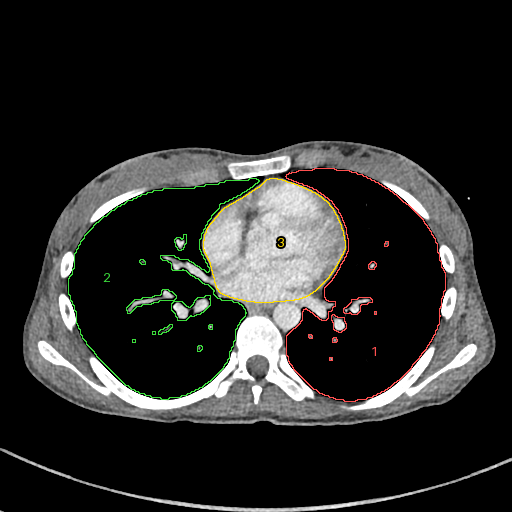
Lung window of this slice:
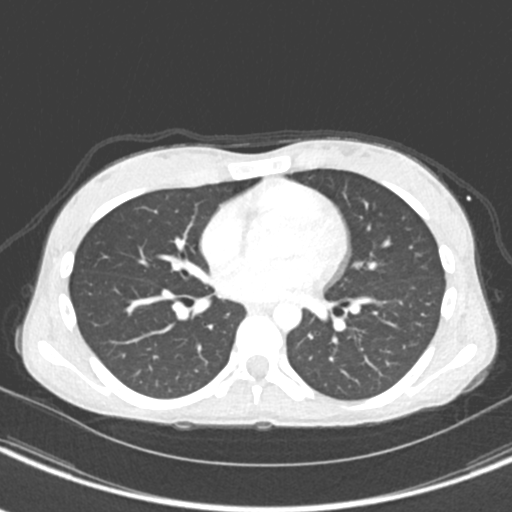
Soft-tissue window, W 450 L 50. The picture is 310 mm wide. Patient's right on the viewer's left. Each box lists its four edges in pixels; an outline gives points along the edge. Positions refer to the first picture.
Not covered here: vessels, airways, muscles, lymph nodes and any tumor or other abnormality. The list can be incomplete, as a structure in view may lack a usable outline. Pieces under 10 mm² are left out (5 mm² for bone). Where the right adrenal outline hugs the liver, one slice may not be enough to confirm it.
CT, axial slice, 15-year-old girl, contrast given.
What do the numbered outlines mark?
1: left lung
2: right lung
3: heart
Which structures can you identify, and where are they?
Right breast: outline (183, 153) (205, 154) (212, 159) (193, 171) (139, 185) (108, 198) (77, 227) (60, 248) (54, 247) (54, 233) (61, 216) (77, 194) (98, 176) (135, 158)
Right lung: outline (249, 178) (259, 181) (240, 195) (221, 203) (201, 234) (199, 248) (209, 267) (208, 272) (187, 259) (160, 256) (171, 263) (173, 270) (186, 270) (208, 284) (218, 298) (238, 302) (245, 309) (245, 316) (235, 330) (227, 362) (202, 387) (180, 397) (161, 399) (131, 389) (96, 356) (82, 338) (76, 323) (76, 312) (68, 294) (68, 278) (80, 241) (103, 216) (141, 194) (163, 188) (193, 188) with a hole (184, 234) (186, 242) (179, 250) (174, 240) (177, 237) (182, 239) with a hole (163, 289) (176, 297) (142, 304) (127, 312) (126, 308) (135, 299) (160, 295) with a hole (206, 295) (210, 296) (210, 304) (185, 320) (178, 320) (171, 309) (174, 301) (190, 307) (198, 297)
Heart: outline (269, 178) (297, 184) (326, 200) (341, 224) (345, 249) (329, 277) (305, 297) (273, 302) (229, 297) (216, 288) (203, 249) (204, 234) (224, 207)
Spinal canal: outline (253, 356) (260, 357) (267, 362) (267, 370) (262, 376) (253, 375) (248, 370) (248, 361)
Esophagus: left=250, top=304, right=270, bottom=315
Left lung: outline (314, 168) (356, 172) (396, 194) (431, 231) (445, 272) (439, 324) (431, 341) (399, 380) (366, 399) (344, 401) (319, 393) (293, 369) (286, 355) (286, 335) (302, 319) (303, 309) (322, 320) (328, 317) (328, 311) (335, 302) (325, 299) (324, 287) (348, 250) (346, 228) (332, 202) (315, 189) (285, 176) (289, 172) with a hole (359, 297) (369, 297) (372, 301) (361, 304) (356, 314) (345, 313) (343, 309) (352, 299) with a hole (333, 314) (344, 318) (346, 327) (340, 332) (333, 328)
Left breast: outline (334, 149) (347, 156) (356, 150) (385, 152) (403, 158) (425, 171) (450, 195) (459, 209) (467, 238) (465, 255) (462, 257) (457, 253) (432, 215) (410, 190) (375, 173) (328, 160) (327, 155)
Bones: outline (255, 315) (267, 318) (275, 326) (281, 337) (278, 354) (285, 356) (289, 366) (311, 390) (312, 397) (295, 400) (277, 384) (268, 381) (267, 358) (254, 354) (245, 363) (253, 379) (231, 379) (238, 368) (236, 364) (221, 380) (231, 383) (220, 397) (212, 394) (168, 409) (141, 408) (113, 392) (107, 395) (101, 393) (72, 369) (47, 360) (38, 349) (38, 342) (48, 343) (80, 373) (99, 386) (105, 385) (93, 370) (91, 358) (97, 360) (130, 390) (156, 400) (175, 400) (200, 390) (225, 368) (232, 353) (238, 352) (236, 343) (240, 326) (247, 318); outline (61, 294) (63, 294) (69, 300) (73, 310) (75, 321) (71, 329) (69, 329) (66, 326) (60, 313) (59, 297); left=60, top=252, right=73, bottom=277; outline (133, 190) (142, 191) (122, 201) (97, 219) (93, 221) (90, 220) (96, 210) (107, 201); outline (281, 156) (285, 156) (289, 159) (289, 166) (285, 170) (275, 173) (235, 178) (232, 175) (229, 168) (229, 165) (234, 163) (251, 162); left=252, top=385, right=261, bottom=403; outline (469, 344) (474, 344) (476, 350) (468, 361) (460, 366) (450, 368) (440, 373) (413, 395) (410, 396) (403, 392) (390, 402) (379, 407) (351, 409) (353, 406) (364, 404) (394, 386) (412, 369) (431, 347) (434, 349) (433, 354) (428, 364) (410, 386) (411, 387) (417, 386) (429, 376) (447, 365) (463, 348); outline (384, 182) (397, 186) (414, 197) (427, 212) (428, 217) (426, 218) (422, 216); outline (443, 245) (450, 250) (453, 256) (454, 270) (452, 272) (447, 271) (442, 264) (442, 260) (440, 257) (440, 248); outline (450, 288) (455, 289) (456, 300) (452, 314) (448, 318) (446, 318) (442, 314) (441, 310) (444, 296)
Skin surface: outline (314, 140) (357, 142) (401, 154) (427, 171) (461, 210) (471, 234) (475, 271) (493, 326) (495, 345) (487, 364) (456, 395) (440, 404) (389, 419) (347, 425) (165, 422) (112, 415) (82, 407) (61, 397) (34, 376) (23, 356) (22, 334) (48, 240) (62, 211) (91, 180) (124, 160) (158, 150) (205, 147) (238, 154) (261, 154)